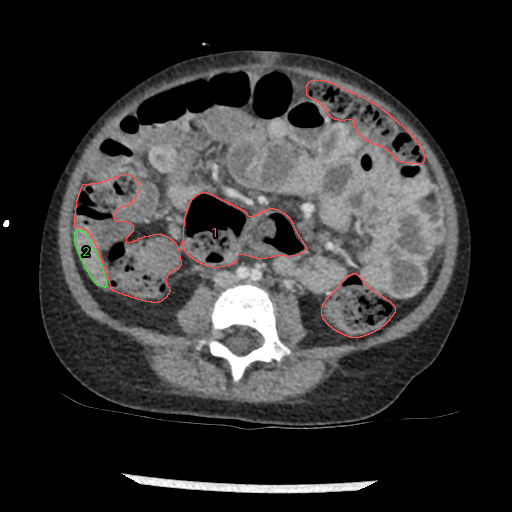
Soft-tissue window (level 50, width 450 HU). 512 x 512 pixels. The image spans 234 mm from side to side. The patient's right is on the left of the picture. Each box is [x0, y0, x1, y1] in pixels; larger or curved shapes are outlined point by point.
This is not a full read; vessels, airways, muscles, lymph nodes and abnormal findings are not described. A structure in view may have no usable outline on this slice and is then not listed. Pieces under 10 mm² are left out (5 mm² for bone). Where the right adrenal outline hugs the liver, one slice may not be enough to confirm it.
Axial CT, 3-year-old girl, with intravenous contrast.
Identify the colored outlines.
1: large bowel
2: liver
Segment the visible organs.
| Structure | Location |
|---|---|
| Liver | outline 76,230 84,231 93,245 105,275 107,283 105,287 97,285 94,282 80,259 74,244 74,232 |
| Large bowel | outline 121,174 133,176 139,185 132,202 114,213 117,221 133,225 126,241 162,234 172,239 179,251 181,265 167,276 170,291 158,302 137,299 110,289 92,237 85,229 74,226 76,200 82,184 101,182; outline 202,192 244,210 249,216 269,208 283,212 292,221 307,248 291,256 257,258 239,254 234,263 219,267 196,261 182,246 183,226 189,202; outline 311,80 328,81 379,106 418,142 424,154 423,163 398,161 383,147 364,139 356,131 351,119 332,118 317,101 306,94 306,85; outline 352,273 356,273 374,292 389,300 395,307 395,312 383,326 360,337 350,337 336,331 325,322 321,315 321,307 325,299 346,276 |
| Small bowel | outline 242,68 286,70 295,84 295,100 312,100 332,122 350,123 359,137 386,151 397,163 425,166 442,198 445,239 430,256 428,280 417,294 401,299 372,287 360,274 356,259 364,247 363,239 354,232 341,232 324,225 316,202 311,198 259,191 237,183 226,168 229,148 220,141 203,148 195,160 191,179 208,184 214,190 200,190 190,196 183,211 179,239 169,234 163,220 137,222 116,218 117,210 134,202 141,183 128,171 99,180 86,177 92,152 108,129 135,103 156,91 198,76 |
| Bone | outline 237,286 252,286 267,294 273,308 277,338 289,352 285,352 278,360 272,358 269,361 258,359 250,362 236,380 229,361 222,356 214,355 210,351 210,343 217,342 234,355 243,357 261,347 265,341 263,335 250,325 233,323 224,328 214,327 212,314 216,302 222,293 |
| Body surface (skin) | outline 223,51 306,54 330,60 365,76 397,99 427,130 445,155 461,189 470,231 470,263 458,315 433,361 388,407 362,422 296,429 124,407 96,395 81,384 61,362 46,333 39,293 42,234 52,195 76,147 113,104 147,79 189,58 |